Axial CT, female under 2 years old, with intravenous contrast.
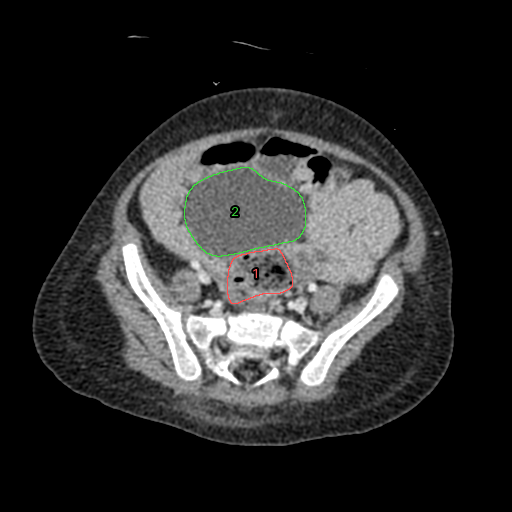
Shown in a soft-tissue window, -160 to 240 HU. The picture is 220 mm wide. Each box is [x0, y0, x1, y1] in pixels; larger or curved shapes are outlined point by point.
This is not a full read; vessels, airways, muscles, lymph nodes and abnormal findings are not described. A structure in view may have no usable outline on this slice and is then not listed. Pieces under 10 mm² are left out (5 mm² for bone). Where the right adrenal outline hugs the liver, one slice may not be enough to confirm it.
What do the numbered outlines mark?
1: large bowel
2: bladder
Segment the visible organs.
Small bowel: outline 270,135 285,136 317,147 349,175 350,181 358,178 370,180 377,194 387,194 393,200 399,217 398,233 363,283 344,285 294,275 282,244 299,241 306,231 308,213 304,196 286,181 268,177 249,164 229,166 201,175 186,187 182,199 181,224 185,232 203,254 218,258 226,266 223,291 203,262 179,255 150,231 140,206 139,189 162,163 209,142
Bladder: outline 240,167 252,168 264,178 281,182 297,191 305,207 305,227 293,241 234,254 211,255 201,249 186,227 186,196 198,181
Large bowel: outline 274,248 280,250 287,263 292,276 292,286 280,293 263,293 238,303 231,303 227,294 227,276 232,259 241,254
Bone: outline 128,244 133,244 136,247 143,271 159,298 168,308 180,314 185,341 200,368 199,374 194,379 186,379 179,375 168,341 159,322 131,286 122,249; outline 191,316 202,318 222,318 225,322 225,332 222,334 214,335 210,339 206,349 199,347 194,342 187,328 188,319; [211, 355, 238, 383]; outline 243,314 262,314 279,318 281,324 277,330 277,340 281,338 280,334 284,325 288,321 292,321 313,332 317,337 317,341 292,364 289,362 290,351 286,345 274,343 265,347 252,343 238,343 228,337 227,334 230,329 228,318; [257, 368, 278, 384]; outline 384,275 392,279 397,288 396,294 379,313 345,341 333,357 323,379 318,384 308,385 305,383 301,379 302,372 320,350 326,338 351,321 366,306
Body surface (skin): outline 251,87 307,92 336,102 367,120 409,163 443,223 452,260 453,348 449,363 439,382 424,399 406,413 374,429 279,446 245,446 212,441 125,413 74,391 51,372 36,348 33,314 41,286 86,209 118,165 150,132 182,108 219,92